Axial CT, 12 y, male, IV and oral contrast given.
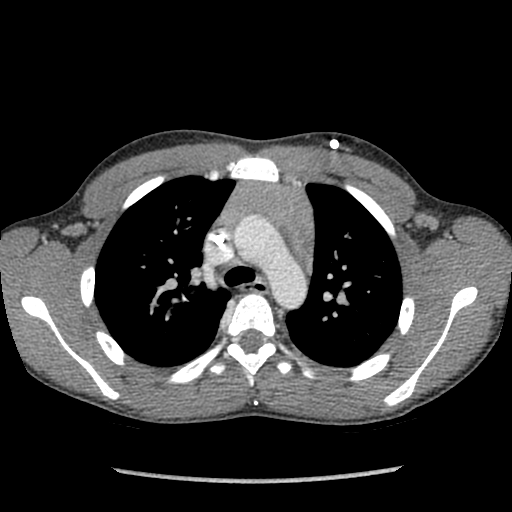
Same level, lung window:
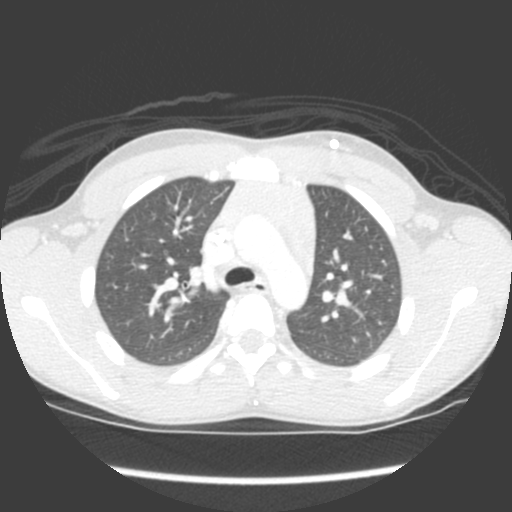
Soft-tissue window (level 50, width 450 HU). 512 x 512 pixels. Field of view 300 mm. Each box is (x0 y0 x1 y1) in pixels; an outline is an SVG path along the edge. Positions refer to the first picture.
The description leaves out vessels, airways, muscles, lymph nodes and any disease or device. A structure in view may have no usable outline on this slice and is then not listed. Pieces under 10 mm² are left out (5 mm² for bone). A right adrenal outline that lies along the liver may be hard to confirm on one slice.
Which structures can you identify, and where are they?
The vertebral canal is at outline M252 329L260 332L262 335V343L257 349L247 350L244 349L240 344V338L245 331Z. Right lung: outline M188 176L209 182L230 180L233 186L203 236L200 264L189 268V280L178 290V295L169 299L163 320L168 322L172 311L189 302L188 297L202 284L211 292L224 290L229 297L213 338L200 353L180 363L156 365L128 353L111 333L96 302V268L109 235L125 212L160 186Z with a hole M178 216L182 217L180 229L190 224L192 227L175 236L171 231Z with a hole M175 271L179 274L178 288L165 292L160 297V307L150 316L147 304L155 291L154 285L162 283Z. Left lung: outline M310 184L333 186L358 202L383 229L399 266L401 300L397 320L377 348L353 365H331L312 358L293 341L286 323L287 316L306 301L314 273L316 219L307 190Z with a hole M347 279L352 281L346 290L350 306H338L333 301L321 299L324 290L336 291Z. The thymus is at outline M246 180L281 184L303 191L311 207L313 244L309 245L301 230L294 223L268 211L249 210L236 219L224 220L220 213L223 207L236 185Z. Esophagus: outline M258 281H263L268 285L269 291L267 294L249 293L241 291L242 286L248 283Z. Bone at outline M27 296L38 298L43 302L62 340L73 352L89 363L97 374L117 393V396L115 398L109 397L102 392L86 369L63 346L55 332L46 321L37 316L31 315L24 309L22 305V300Z; outline M89 269L93 270L94 273L93 293L89 303L85 304L82 300L80 283L82 275L85 271Z; outline M100 332L108 335L121 349L122 359L120 363H115L112 361L103 350L97 338V335Z; outline M155 178H160L161 182L133 203L125 205L127 198L136 188L145 182Z; outline M215 348H218V351L196 377L188 381L174 380V376L179 370Z; (212 366 222 373); outline M249 295L260 296L269 306L274 327V331L271 335H266L254 327L244 329L236 335L231 334L228 330V312L232 311L244 297Z; outline M266 343L272 344L275 349L273 353L263 362L251 376L248 374L246 369L228 353V347L231 344L238 345L246 354H255Z; outline M243 158H264L271 161L277 169V178L274 181H269L263 179H245L240 177H234L229 166Z; (278 362 290 372); outline M349 187L355 188L363 192L381 208L393 226L392 232L388 231L348 190Z; outline M381 354L387 356V362L378 372L364 379L353 378L354 371L360 365Z; outline M467 287L475 288L477 291L475 298L472 302L460 308L455 313L447 328L441 344L419 373L412 392L406 398L392 405L387 403L385 400L386 397L404 383L423 364L441 338L448 323L453 298L459 291Z; outline M406 299L411 300L413 303V317L408 329L405 332H403L400 328L399 318L402 303Z. Body surface (skin): outline M179 129L253 139L308 132L349 134L388 153L434 196L476 208L491 216L510 232L511 280L510 299L490 351L467 376L428 403L395 419L355 426L297 423L258 416L203 423H147L116 415L39 381L20 355L1 300V230L62 204L101 161L125 144L149 134Z.